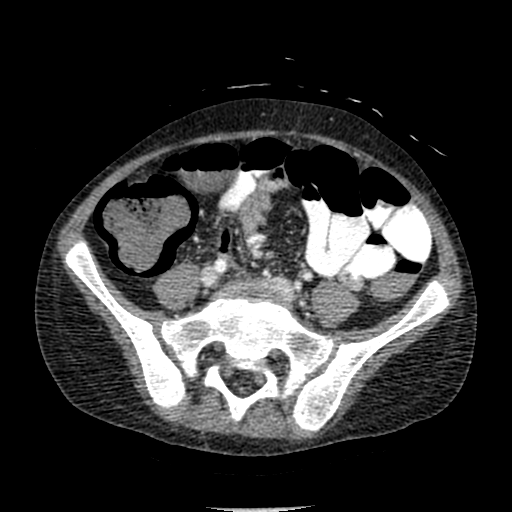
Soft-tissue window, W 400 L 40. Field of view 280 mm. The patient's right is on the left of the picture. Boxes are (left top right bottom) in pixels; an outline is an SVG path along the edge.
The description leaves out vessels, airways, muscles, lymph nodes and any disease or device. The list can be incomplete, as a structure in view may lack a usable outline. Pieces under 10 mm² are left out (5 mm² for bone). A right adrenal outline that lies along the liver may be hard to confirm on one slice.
Axial CT image, boy, 12 years old, IV and oral contrast given.
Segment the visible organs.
Large intestine: outline M262 132L314 138L352 153L358 163L356 182L360 211L349 213L333 207L315 183L295 180L281 161L266 167L243 168L208 207L165 271L151 278H140L124 273L113 264L108 255V245L93 226L94 206L110 187L149 160L175 148L201 140Z; outline M400 257L408 261L421 264L418 276L408 291L402 296L389 300L377 297L372 291L373 281L376 278L390 272L394 268Z
Small intestine: outline M278 165L283 167L295 185L314 186L329 208L349 216H360L363 212L360 171L370 165L385 169L410 193L425 219L431 235L427 259L419 264L398 253L387 271L368 279L359 290L351 289L336 276H324L305 260L309 221L303 204L289 191L276 194L267 208L264 227L267 232L265 245L271 251L269 256L253 259L245 242L237 238L231 254L226 258L219 257L215 252V242L224 221L226 197L238 173L249 169L268 170Z
Bones: outline M79 243H83L87 248L95 269L110 295L122 308L151 326L161 350L178 369L184 391L175 404L165 406L154 400L146 384L142 365L131 338L108 307L68 265L66 256Z; outline M220 296L250 303L268 301L281 306L303 328L332 343L327 358L306 373L288 393L286 383L291 361L283 350L274 347L251 367L245 368L239 359L229 354L223 342L213 340L199 349L194 371L188 374L174 347L162 336V326L200 312Z; outline M212 367H215L217 369L218 374L227 389L238 398H246L261 389L267 381V372L271 373L274 376L277 392L273 396L260 397L256 399L246 408L243 414L238 419H236L232 416L228 401L222 392L216 387L208 385L205 382L208 371Z; outline M432 282H437L443 288L447 298L446 306L379 347L350 378L333 413L318 428H303L294 417V408L304 386L326 370L342 344L365 342L398 323Z
Skin surface: outline M244 97L315 102L357 114L401 146L441 197L467 256L477 319L473 354L465 380L451 402L435 415L380 436L282 455L234 456L172 445L97 419L73 405L54 381L38 343L34 300L42 251L59 214L96 175L152 132L200 108Z